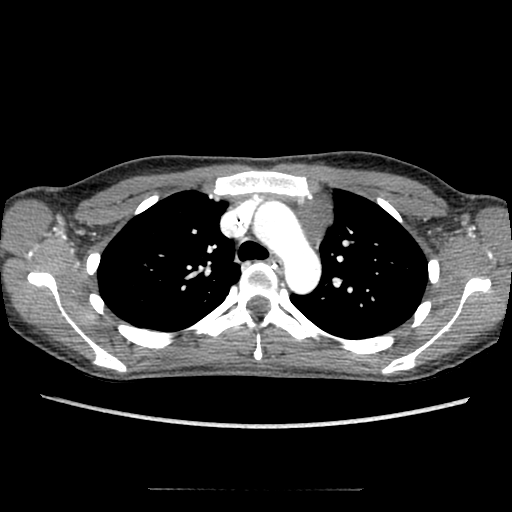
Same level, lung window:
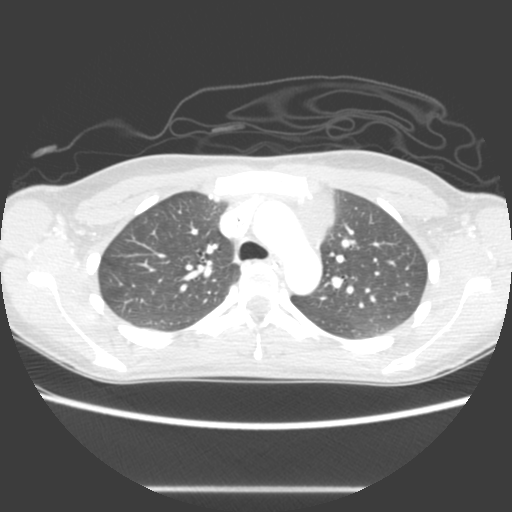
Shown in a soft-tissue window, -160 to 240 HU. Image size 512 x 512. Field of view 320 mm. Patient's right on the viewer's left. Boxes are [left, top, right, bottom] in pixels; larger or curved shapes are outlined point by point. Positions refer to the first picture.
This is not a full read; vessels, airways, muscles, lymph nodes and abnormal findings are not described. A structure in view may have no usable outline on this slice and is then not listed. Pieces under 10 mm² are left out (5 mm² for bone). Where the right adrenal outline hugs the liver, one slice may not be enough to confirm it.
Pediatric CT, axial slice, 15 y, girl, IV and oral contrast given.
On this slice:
The right lung is at outline 183,188 199,188 210,197 227,201 220,227 231,239 225,255 240,274 239,280 219,305 185,329 162,332 130,325 115,317 98,293 95,275 102,250 129,218. The vertebral canal is at [246, 295, 271, 318]. Esophagus at [267, 255, 283, 275]. The left lung is at outline 339,190 364,198 387,213 412,238 427,265 425,286 413,312 390,329 367,337 342,337 326,331 309,319 291,299 294,294 306,296 312,293 320,283 320,246 336,219 336,194 with a hole 345,237 355,242 344,248 341,240 with a hole 339,253 344,257 341,263 335,260 with a hole 334,275 343,280 339,288 330,283. The bone is at outline 31,272 46,272 53,277 59,301 64,311 73,319 75,325 86,337 121,362 125,367 124,370 121,371 114,368 99,365 95,362 96,354 93,348 83,336 73,327 71,323 67,323 65,321 51,290 47,286 35,285 28,280 28,275; [86, 254, 99, 273]; [90, 294, 103, 313]; [119, 326, 169, 347]; [136, 196, 157, 212]; outline 256,263 263,263 271,269 277,280 277,290 285,290 293,306 322,333 297,339 272,322 264,324 271,305 269,300 260,294 252,296 245,304 253,322 252,326 244,322 228,327 216,335 199,333 194,329 195,324 224,301 233,287 239,286 243,269; [214, 171, 309, 196]; [254, 344, 261, 359]; [343, 336, 392, 353]; [378, 199, 400, 220]; outline 472,278 487,279 490,282 489,288 486,291 474,291 465,299 457,317 446,330 425,347 414,358 413,365 411,367 406,369 397,369 390,372 384,372 383,370 394,360 405,356 422,347 454,317 459,307 465,286 468,281; [413, 302, 429, 326]; [428, 260, 439, 282]. Body surface (skin): outline 345,150 373,152 407,162 458,190 496,197 507,208 511,229 510,298 495,340 461,365 421,381 398,385 248,375 118,383 90,377 47,356 29,345 12,327 1,298 0,239 1,213 15,194 33,187 70,184 122,162 149,156 265,158.